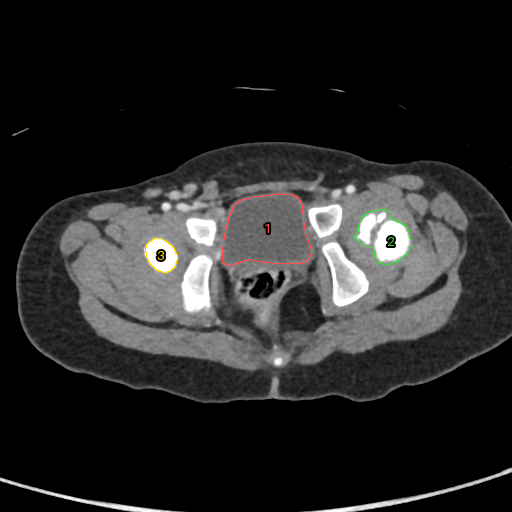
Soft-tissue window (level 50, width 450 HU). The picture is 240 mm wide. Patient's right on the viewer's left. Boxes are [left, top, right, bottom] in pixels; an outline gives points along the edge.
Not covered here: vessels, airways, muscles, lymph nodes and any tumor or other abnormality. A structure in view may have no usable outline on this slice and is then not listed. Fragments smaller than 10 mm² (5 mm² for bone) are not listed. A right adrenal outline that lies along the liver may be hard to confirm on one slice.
Axial CT, male aged 2, with contrast.
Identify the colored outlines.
1: urinary bladder
2: left femoral head
3: right femoral head
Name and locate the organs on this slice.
- Urinary bladder: outline 280,193 294,195 302,204 305,233 311,248 309,258 302,263 271,263 249,259 232,265 224,264 223,239 233,205 244,198
- Rectum: [232, 266, 291, 326]
- Right femoral head: [145, 238, 177, 272]
- Left femoral head: [353, 209, 411, 264]
- Other bones: [182, 255, 211, 311]; [186, 218, 215, 245]; [309, 205, 341, 236]; outline 331,242 339,246 344,256 363,273 367,281 366,291 354,301 344,305 336,304 333,299 334,286 332,271 323,251 323,247
- Outer skin contour: outline 248,142 297,142 333,148 383,163 433,160 460,168 478,180 510,212 510,341 444,375 375,399 358,401 326,396 297,401 257,399 223,403 195,401 79,373 53,361 32,344 18,313 16,268 24,241 44,212 71,196 134,184 168,172 205,152